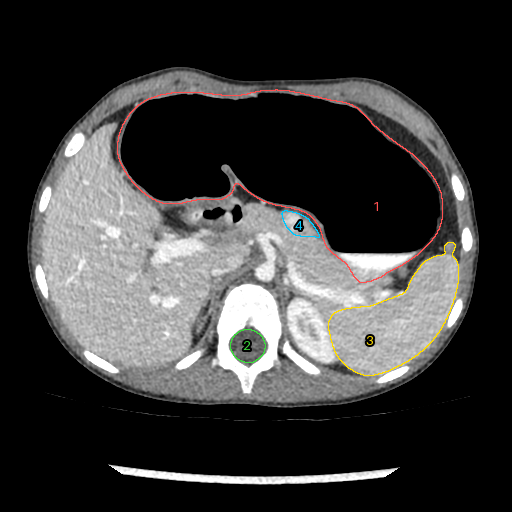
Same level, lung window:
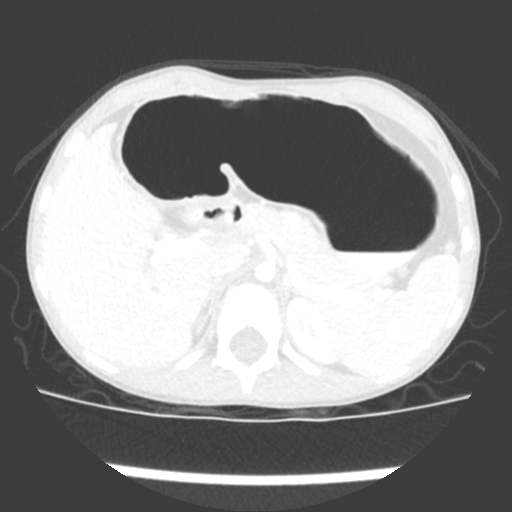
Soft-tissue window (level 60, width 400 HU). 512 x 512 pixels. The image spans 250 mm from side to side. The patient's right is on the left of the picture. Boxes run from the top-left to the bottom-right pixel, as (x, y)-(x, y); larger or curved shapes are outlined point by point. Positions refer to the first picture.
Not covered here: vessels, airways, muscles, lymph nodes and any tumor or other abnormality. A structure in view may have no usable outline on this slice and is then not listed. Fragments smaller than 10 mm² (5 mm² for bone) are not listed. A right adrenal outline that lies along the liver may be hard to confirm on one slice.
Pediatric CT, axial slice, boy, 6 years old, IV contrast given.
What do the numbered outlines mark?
1: stomach
2: spinal canal
3: spleen
4: small intestine
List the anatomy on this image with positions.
- Spinal canal: (230, 329)-(265, 362)
- Liver: outline (109, 124) (115, 124) (109, 147) (116, 169) (162, 217) (147, 249) (147, 260) (152, 266) (236, 242) (242, 242) (250, 249) (248, 255) (231, 255) (212, 264) (209, 285) (191, 329) (191, 344) (176, 358) (156, 365) (123, 363) (84, 347) (60, 316) (44, 269) (43, 228) (54, 188) (79, 149) (100, 128)
- Spleen: outline (447, 242) (455, 244) (452, 255) (458, 264) (458, 283) (447, 318) (433, 340) (408, 361) (382, 373) (363, 375) (348, 368) (332, 346) (328, 330) (331, 315) (341, 309) (369, 306) (401, 294) (425, 260) (445, 252)
- Stomach: outline (275, 89) (352, 104) (427, 168) (441, 192) (442, 219) (435, 236) (417, 255) (381, 277) (359, 282) (347, 265) (326, 247) (319, 227) (303, 211) (263, 201) (237, 183) (232, 192) (222, 199) (162, 203) (142, 192) (124, 171) (117, 154) (118, 135) (129, 113) (144, 100) (171, 92) (240, 95)
- Pancreas: outline (249, 203) (258, 203) (275, 209) (284, 228) (293, 236) (318, 239) (348, 269) (357, 283) (365, 284) (385, 276) (390, 276) (392, 280) (372, 302) (352, 291) (333, 289) (307, 281) (298, 273) (293, 261) (284, 252) (280, 236) (270, 231) (246, 233) (243, 230) (242, 223); (315, 298)-(341, 315)
- Duodenum: (181, 198)-(245, 227)
- Small intestine: (281, 210)-(319, 237)
- Right adrenal gland: outline (215, 280) (216, 288) (212, 309) (204, 325) (197, 333) (197, 324) (204, 301)
- Left adrenal gland: (284, 286)-(300, 303)
- Left kidney: (287, 297)-(335, 364)
- Skeleton: (35, 265)-(48, 297); (39, 187)-(51, 211); (65, 133)-(84, 156); (84, 350)-(117, 372); (176, 351)-(200, 369); outline (243, 284) (260, 286) (273, 296) (281, 324) (276, 349) (277, 358) (270, 368) (256, 375) (248, 393) (244, 392) (239, 378) (231, 369) (226, 369) (217, 362) (213, 363) (214, 360) (218, 360) (217, 326) (224, 301) (235, 287) with a hole (248, 319) (268, 343) (267, 351) (249, 367) (240, 363) (228, 348) (229, 339) (245, 325); outline (286, 342) (292, 350) (314, 365) (319, 370) (319, 372) (317, 374) (311, 374) (302, 369) (284, 352) (283, 346); (377, 365)-(408, 383); (447, 299)-(462, 326); (451, 175)-(464, 200); (461, 227)-(472, 251)
- Outer skin contour: outline (182, 67) (251, 82) (368, 78) (399, 90) (435, 121) (469, 184) (477, 224) (478, 251) (473, 289) (465, 315) (445, 348) (419, 374) (384, 393) (341, 405) (192, 405) (151, 399) (117, 387) (83, 366) (63, 346) (38, 302) (28, 267) (28, 227) (40, 180) (65, 134) (106, 93) (138, 76)